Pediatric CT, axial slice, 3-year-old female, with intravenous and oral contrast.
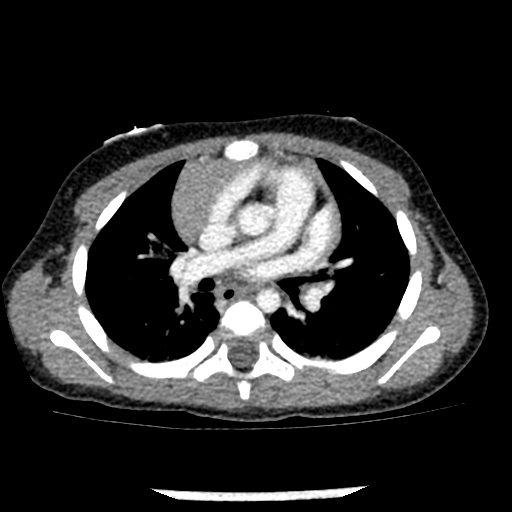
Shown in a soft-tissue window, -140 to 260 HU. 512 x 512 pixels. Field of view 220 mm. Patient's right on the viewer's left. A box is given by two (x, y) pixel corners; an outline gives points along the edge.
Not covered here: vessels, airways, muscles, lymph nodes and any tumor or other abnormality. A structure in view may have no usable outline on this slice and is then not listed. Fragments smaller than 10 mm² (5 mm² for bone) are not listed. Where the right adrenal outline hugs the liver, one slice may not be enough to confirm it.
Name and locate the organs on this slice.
- Right lung: outline (174, 164) (179, 165) (179, 170) (169, 196) (169, 219) (178, 241) (173, 245) (146, 226) (143, 236) (147, 250) (133, 257) (138, 261) (166, 263) (164, 272) (149, 284) (152, 286) (167, 278) (170, 280) (169, 290) (175, 295) (175, 304) (169, 311) (170, 323) (161, 336) (153, 339) (150, 348) (128, 341) (122, 344) (110, 336) (90, 303) (86, 289) (88, 257) (96, 239) (121, 206) with a hole (143, 271) (153, 273) (129, 282) (110, 282); outline (201, 297) (205, 297) (208, 306) (213, 312) (217, 314) (217, 320) (215, 324) (201, 337) (202, 338) (200, 341) (196, 340) (193, 346) (187, 342) (187, 338) (184, 335) (181, 338) (180, 342) (174, 345) (171, 337) (174, 328) (173, 325) (179, 328) (185, 326) (188, 323) (187, 317) (185, 315) (186, 314) (192, 320) (195, 319) (201, 324) (204, 322) (204, 318) (199, 314) (199, 311) (206, 312) (207, 309) (199, 302) (201, 300); about 20.3 cm² on this slice
- Left lung: (272, 313)-(293, 334); outline (322, 162) (344, 172) (381, 205) (393, 221) (407, 257) (407, 279) (399, 301) (381, 330) (363, 342) (337, 331) (323, 317) (325, 312) (335, 312) (338, 306) (346, 303) (341, 299) (326, 304) (340, 283) (339, 273) (344, 271) (349, 278) (357, 256) (355, 253) (338, 258) (333, 256) (344, 237) (344, 220) (336, 193) (322, 170); about 16.3 cm² on this slice
- Heart: outline (262, 160) (284, 161) (308, 171) (329, 203) (333, 225) (323, 251) (306, 269) (260, 282) (239, 277) (217, 265) (200, 248) (199, 237) (226, 182) (241, 169); about 22.7 cm² on this slice
- Thymus: outline (268, 153) (307, 156) (316, 164) (334, 200) (341, 227) (341, 236) (332, 251) (326, 255) (334, 231) (334, 213) (325, 190) (305, 167) (273, 158) (253, 161) (233, 173) (217, 192) (195, 241) (191, 245) (186, 244) (178, 234) (172, 217) (174, 190) (185, 165) (197, 157) (240, 162); about 8.2 cm² on this slice
- Esophagus: (219, 283)-(258, 302); about 1.2 cm² on this slice
- Skeleton: outline (58, 329) (65, 332) (81, 350) (105, 374) (111, 378) (111, 382) (106, 381) (102, 378) (75, 351) (67, 347) (57, 346) (54, 344) (50, 339) (49, 335) (54, 330); (72, 246)-(87, 294); outline (80, 306) (85, 308) (94, 317) (103, 330) (108, 348) (107, 351) (104, 351) (100, 348) (85, 330) (79, 318) (78, 309); outline (122, 192) (125, 192) (125, 196) (117, 209) (109, 219) (101, 227) (97, 229) (96, 222) (100, 214) (108, 204); outline (208, 337) (213, 340) (213, 349) (192, 367) (184, 377) (149, 377) (138, 373) (130, 365) (132, 363) (155, 364) (179, 360) (192, 354) (205, 342); outline (222, 344) (225, 344) (227, 347) (227, 359) (231, 365) (233, 374) (230, 375) (224, 371) (217, 371) (202, 381) (197, 380) (193, 376) (194, 370) (206, 360) (215, 355); (221, 301)-(264, 335); (226, 141)-(257, 160); (238, 381)-(249, 399); outline (393, 331) (396, 332) (395, 337) (387, 349) (373, 363) (357, 372) (349, 374) (334, 373) (326, 367) (303, 365) (299, 368) (291, 364) (294, 374) (289, 380) (267, 372) (258, 376) (247, 377) (259, 359) (259, 345) (261, 342) (264, 342) (269, 351) (276, 357) (288, 364) (290, 363) (272, 346) (272, 340) (275, 335) (292, 351) (308, 360) (338, 362) (359, 353) (382, 336); outline (342, 161) (351, 164) (359, 170) (372, 183) (376, 192) (373, 193) (356, 180) (344, 168) (341, 163); outline (431, 325) (435, 326) (440, 331) (439, 337) (435, 341) (418, 348) (383, 383) (379, 383) (378, 380) (413, 345) (425, 329); (396, 211)-(416, 254); outline (417, 271) (420, 272) (421, 275) (421, 288) (419, 296) (412, 312) (408, 317) (403, 319) (398, 310) (400, 303) (411, 277)
- Outer skin contour: outline (294, 114) (341, 116) (362, 122) (396, 142) (417, 164) (473, 264) (485, 293) (485, 332) (467, 364) (435, 393) (401, 409) (344, 418) (260, 423) (217, 421) (174, 412) (116, 409) (62, 397) (39, 384) (22, 358) (1, 303) (4, 299) (1, 279) (38, 228) (58, 189) (74, 167) (107, 140) (136, 128)